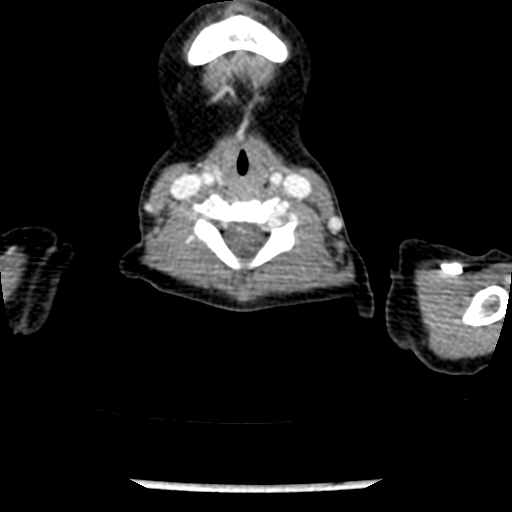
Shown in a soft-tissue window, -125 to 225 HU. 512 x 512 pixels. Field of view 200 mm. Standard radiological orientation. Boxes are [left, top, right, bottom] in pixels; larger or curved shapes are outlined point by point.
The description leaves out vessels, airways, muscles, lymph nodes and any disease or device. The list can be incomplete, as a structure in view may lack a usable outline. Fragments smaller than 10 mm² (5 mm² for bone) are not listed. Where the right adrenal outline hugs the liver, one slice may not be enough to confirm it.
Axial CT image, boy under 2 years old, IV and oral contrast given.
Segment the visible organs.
| Structure | Location |
|---|---|
| Spinal canal | [228, 224, 260, 255] |
| Skeleton | outline 213,194 230,206 236,201 248,202 257,200 263,203 273,198 277,198 279,204 286,202 287,206 284,211 274,217 279,221 279,224 274,224 273,226 281,227 291,220 292,215 295,217 296,224 293,229 294,242 292,246 259,265 252,266 251,263 270,238 273,227 268,220 263,223 245,220 225,222 195,210 195,204 202,204; outline 199,219 205,220 218,231 223,242 239,264 238,267 234,268 228,265 202,239 198,237 194,231 194,228; [463, 286, 507, 326] |
| Outer skin contour | [1, 226, 70, 330]; outline 232,0 274,1 302,34 311,59 311,78 302,121 305,140 327,173 349,234 375,278 384,277 400,249 413,240 432,241 472,252 510,253 511,282 506,306 510,305 510,310 489,357 475,371 448,374 432,369 398,344 376,318 344,303 231,311 167,293 132,277 124,269 124,255 136,233 142,184 168,138 168,123 156,75 162,46 173,29 203,1 |